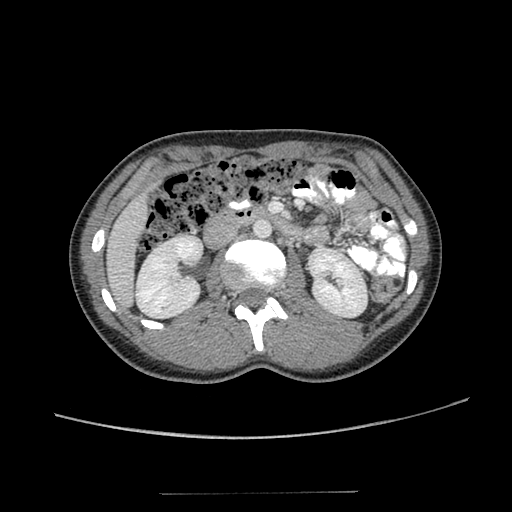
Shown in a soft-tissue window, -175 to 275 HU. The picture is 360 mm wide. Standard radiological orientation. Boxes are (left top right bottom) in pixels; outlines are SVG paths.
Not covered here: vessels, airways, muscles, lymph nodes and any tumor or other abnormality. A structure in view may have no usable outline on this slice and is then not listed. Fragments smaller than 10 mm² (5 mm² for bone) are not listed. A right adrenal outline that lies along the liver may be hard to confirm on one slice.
Axial CT, 16-year-old girl, with intravenous and oral contrast.
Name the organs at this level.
Vertebral canal, liver, duodenum, small bowel, large bowel, right kidney and left kidney.
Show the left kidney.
Outline M320 245L340 252L360 271L367 291V305L359 315L349 318L342 317L325 310L316 301L312 293L313 278L308 267V258L313 249Z.
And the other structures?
- Vertebral canal: outline M252 286L260 288L265 294L264 301L260 305L255 307L248 305L242 298L243 291Z
- Liver: outline M146 190L148 191L145 219L135 241L133 251L132 302L126 307L119 303L110 287L107 270L108 244L114 225L121 213L135 197Z
- Duodenum: outline M254 207L262 208L273 216L285 220L297 227L299 231L292 235L287 234L281 231L271 220L265 217H258L247 224L241 225L234 223L222 216V213L226 209L246 210Z
- Small bowel: (227 200 254 208); outline M319 163L351 170L379 206L392 212L407 246L402 277L396 274L368 273L350 257L347 249L353 245L368 246L380 256L383 254V246L380 240L368 232L355 228L337 203L314 205L291 193L294 185Z; outline M314 225H321L327 227L329 229L331 239L328 242L317 244L304 243L302 239L307 233V229Z
- Large bowel: outline M242 155L295 159L311 165L288 192L273 194L262 204L245 198L228 200L195 232L168 237L137 256L138 243L150 211L149 196L159 182L219 159Z; outline M379 275L399 277L403 281L401 287L392 297L382 301L375 300L372 297L371 292L372 282L374 278Z
- Right kidney: outline M182 235L195 236L202 243L203 251L199 261L195 264L181 263L178 269L182 275L190 276L198 283L200 295L190 307L177 315L169 318L149 317L140 310L135 299L136 280L141 266L155 248Z
- Bone: (92 230 103 251); (102 290 115 309); (142 320 161 329); outline M243 240H261L270 242L282 253L285 259V265L282 268L275 269L269 273L273 278V282L267 283L256 279L248 272L247 268L242 263H237L226 256L229 248L234 243Z; outline M269 298H273L279 304L286 314V317H272L264 324L261 334L263 347L261 350H258L254 344L249 324L244 319H240L236 316L235 309L238 306H243L255 314L265 306Z; (405 221 416 234); (407 271 416 292)
- Body surface (skin): outline M266 128L365 136L378 142L396 159L427 200L439 228L441 268L427 310L408 337L386 357L359 373L336 381H299L268 369H254L216 383H188L161 379L139 371L103 341L76 297L68 256L72 231L83 206L121 160L152 140L197 130Z